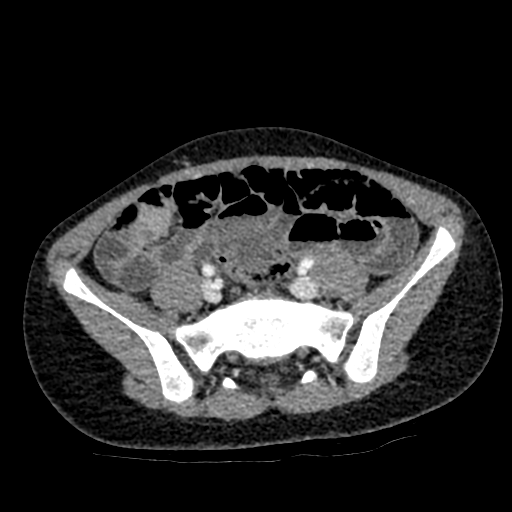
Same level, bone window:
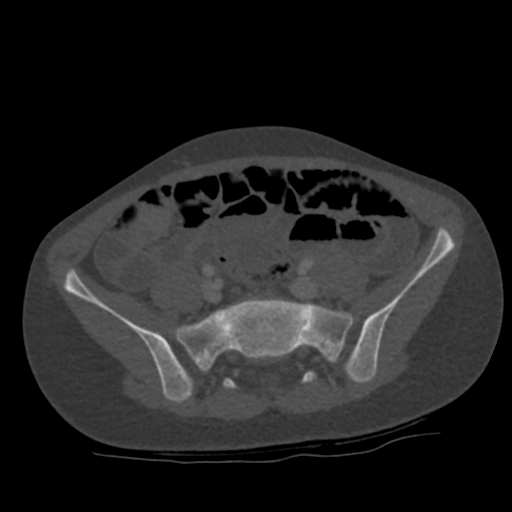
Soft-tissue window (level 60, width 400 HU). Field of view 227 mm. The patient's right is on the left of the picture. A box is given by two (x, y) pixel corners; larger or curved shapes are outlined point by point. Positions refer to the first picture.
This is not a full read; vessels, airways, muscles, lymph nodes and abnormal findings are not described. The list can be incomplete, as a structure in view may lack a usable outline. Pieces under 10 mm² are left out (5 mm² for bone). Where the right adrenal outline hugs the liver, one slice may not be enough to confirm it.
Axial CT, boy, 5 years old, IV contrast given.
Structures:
Small bowel at outline (249, 164) (284, 168) (349, 167) (372, 176) (393, 191) (419, 225) (419, 240) (413, 259) (396, 273) (375, 273) (347, 249) (331, 245) (295, 261) (288, 252) (274, 247) (266, 231) (259, 230) (224, 242) (211, 254) (208, 263) (167, 263) (151, 285) (142, 291) (124, 291) (100, 274) (93, 257) (96, 242) (105, 232) (122, 233) (136, 223) (140, 214) (137, 197) (148, 187) (234, 170). The large bowel is at outline (132, 202) (136, 204) (138, 208) (138, 213) (135, 220) (125, 229) (115, 232) (109, 231) (108, 226) (113, 217) (119, 210); outline (219, 252) (225, 254) (235, 264) (243, 267) (262, 266) (268, 263) (276, 255) (284, 254) (290, 258) (292, 268) (286, 277) (277, 282) (260, 287) (246, 286) (233, 281) (220, 270) (213, 258) (214, 254). Bladder: (225, 233)-(271, 265). Bone at outline (71, 268) (83, 284) (104, 304) (140, 327) (159, 333) (167, 341) (177, 360) (192, 381) (191, 394) (186, 399) (177, 402) (168, 399) (163, 394) (160, 377) (152, 355) (145, 342) (134, 330) (110, 312) (65, 290) (63, 286) (65, 275); outline (249, 299) (310, 303) (350, 314) (353, 321) (345, 333) (337, 359) (327, 361) (321, 367) (317, 361) (321, 352) (316, 347) (304, 345) (290, 352) (291, 360) (288, 362) (252, 365) (246, 364) (246, 356) (241, 352) (227, 349) (215, 357) (207, 370) (199, 368) (176, 338) (176, 329) (195, 324) (217, 310); (223, 371)-(235, 388); (236, 364)-(244, 372); (294, 360)-(315, 382); outline (440, 227) (449, 233) (455, 246) (411, 285) (399, 299) (384, 324) (375, 374) (368, 381) (354, 381) (348, 375) (345, 365) (357, 343) (364, 320) (390, 302) (405, 287) (425, 261). The body surface (skin) is at outline (252, 127) (287, 127) (320, 134) (440, 182) (460, 194) (473, 207) (491, 240) (502, 292) (499, 330) (483, 369) (462, 393) (437, 409) (401, 425) (354, 437) (214, 452) (126, 449) (90, 437) (68, 422) (51, 404) (36, 380) (26, 352) (24, 299) (30, 269) (40, 245) (67, 217) (171, 150) (215, 132).